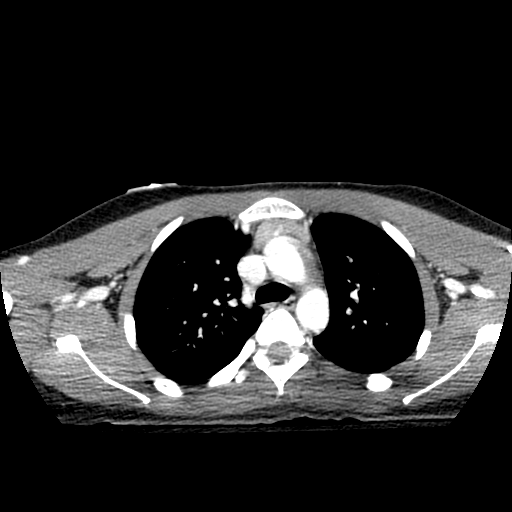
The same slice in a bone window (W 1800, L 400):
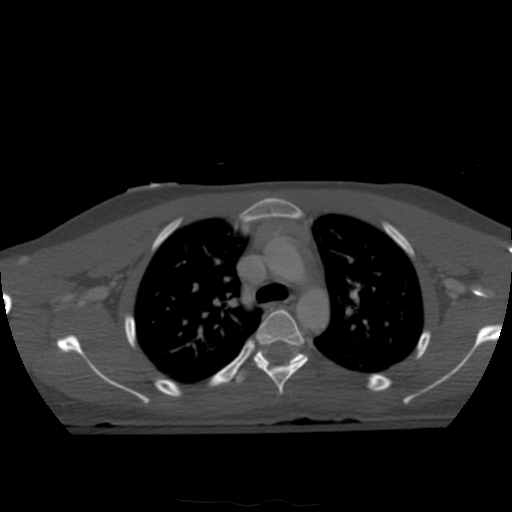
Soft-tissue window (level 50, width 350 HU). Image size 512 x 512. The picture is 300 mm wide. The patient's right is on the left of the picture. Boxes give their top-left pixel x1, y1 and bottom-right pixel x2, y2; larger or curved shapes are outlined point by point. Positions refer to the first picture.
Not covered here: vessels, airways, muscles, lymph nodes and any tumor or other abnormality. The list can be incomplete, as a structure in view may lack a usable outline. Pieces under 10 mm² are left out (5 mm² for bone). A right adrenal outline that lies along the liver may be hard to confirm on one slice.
Transverse CT slice, 13-year-old female, IV contrast given.
Anatomy:
The right lung is at outline [209, 218, 221, 218, 235, 234, 247, 239, 235, 264, 240, 283, 239, 295, 232, 296, 228, 291, 225, 299, 222, 301, 215, 297, 211, 303, 223, 306, 224, 310, 238, 306, 248, 311, 259, 308, 261, 315, 255, 330, 229, 362, 204, 379, 184, 383, 161, 371, 140, 346, 134, 307, 144, 273, 157, 250, 180, 228] with a hole [194, 281, 200, 286, 196, 292, 191, 291] with a hole [200, 324, 204, 328, 204, 339, 195, 340]; 47.5 cm². The thymus is at outline [268, 219, 283, 219, 294, 221, 301, 224, 305, 231, 305, 238, 302, 239, 289, 233, 277, 234, 270, 237, 260, 249, 253, 249, 256, 231, 259, 225]; 3.1 cm². Spinal canal at x1=267 y1=341 x2=291 y2=361. Esophagus: x1=283 y1=295 x2=296 y2=310. The left lung is at outline [327, 214, 350, 216, 382, 232, 403, 251, 417, 277, 423, 310, 421, 332, 405, 357, 379, 371, 359, 371, 340, 365, 320, 351, 314, 342, 330, 323, 330, 295, 324, 264, 312, 233, 315, 220] with a hole [347, 277, 362, 284, 360, 306, 349, 317, 343, 312, 345, 306, 352, 303, 347, 294, 351, 287, 345, 280]; 42.9 cm². Bones: x1=3 y1=292 x2=12 y2=312; outline [68, 334, 73, 334, 78, 338, 81, 348, 87, 358, 104, 375, 127, 388, 143, 394, 149, 399, 149, 401, 147, 403, 144, 403, 134, 394, 106, 382, 94, 372, 87, 362, 79, 354, 74, 352, 56, 353, 58, 351, 58, 347, 55, 344, 56, 340, 59, 337, 63, 337]; x1=124 y1=314 x2=135 y2=348; outline [180, 217, 182, 218, 181, 222, 152, 250, 151, 247, 153, 241, 162, 229, 169, 223]; x1=154 y1=378 x2=181 y2=397; outline [250, 339, 254, 341, 255, 347, 237, 370, 239, 372, 243, 371, 243, 379, 240, 382, 237, 382, 234, 376, 226, 384, 211, 386, 209, 382, 212, 377, 233, 361, 239, 355, 245, 344]; outline [268, 197, 280, 198, 290, 202, 302, 212, 302, 216, 299, 218, 263, 216, 255, 218, 243, 226, 243, 222, 239, 215, 256, 202]; outline [279, 308, 283, 308, 289, 313, 298, 328, 303, 332, 303, 338, 310, 341, 310, 344, 306, 340, 297, 348, 300, 353, 308, 357, 308, 360, 284, 382, 283, 392, 280, 394, 273, 380, 253, 360, 254, 355, 259, 349, 266, 350, 264, 355, 271, 366, 283, 365, 290, 359, 292, 350, 284, 341, 278, 340, 269, 345, 261, 345, 255, 337, 260, 325, 271, 312, 271, 309, 273, 311]; x1=367 y1=374 x2=391 y2=391; outline [382, 222, 387, 222, 392, 225, 406, 238, 413, 249, 413, 256, 411, 256, 386, 232, 382, 225]; outline [492, 323, 498, 323, 500, 325, 498, 335, 494, 342, 486, 342, 479, 345, 467, 359, 465, 364, 448, 378, 428, 390, 416, 395, 407, 403, 404, 403, 403, 399, 406, 396, 415, 394, 426, 388, 452, 370, 463, 359, 464, 356, 473, 346, 477, 331, 482, 326]; x1=416 y1=330 x2=431 y2=359. Skin surface at outline [282, 181, 422, 186, 508, 228, 511, 282, 501, 334, 483, 374, 462, 407, 456, 413, 412, 421, 385, 416, 349, 421, 292, 416, 278, 423, 250, 427, 227, 422, 210, 428, 185, 424, 144, 427, 115, 420, 73, 428, 64, 424, 40, 394, 16, 346, 1, 297, 1, 252, 38, 238, 93, 206, 137, 186, 155, 186, 164, 182, 219, 186].